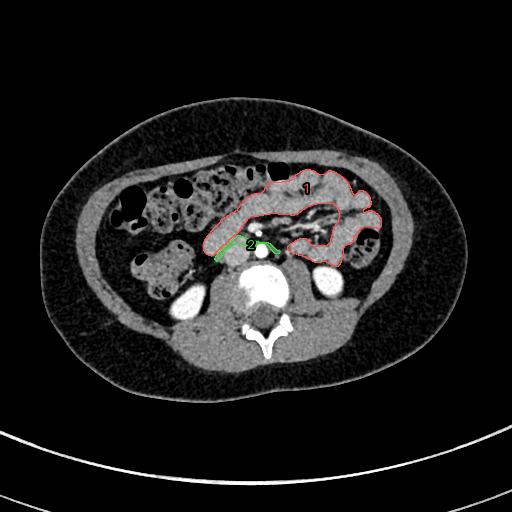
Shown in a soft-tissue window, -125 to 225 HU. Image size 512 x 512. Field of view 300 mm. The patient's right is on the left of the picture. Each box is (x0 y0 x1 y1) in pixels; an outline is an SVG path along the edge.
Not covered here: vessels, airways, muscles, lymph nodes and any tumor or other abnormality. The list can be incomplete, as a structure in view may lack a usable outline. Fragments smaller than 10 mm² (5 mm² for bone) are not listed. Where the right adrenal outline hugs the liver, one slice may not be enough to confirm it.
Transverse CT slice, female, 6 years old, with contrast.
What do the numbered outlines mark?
1: small intestine
2: duodenum
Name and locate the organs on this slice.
- Duodenum: outline M237 235L259 242H268L277 250L280 251L279 253H274L265 243H258L252 250L243 244L236 243L228 247L221 257L216 261L214 258L217 253Z
- Small intestine: outline M305 169L319 174L328 170L336 172L347 181L354 194L363 190L369 195L371 204L363 211L372 210L381 218L378 229L364 226L352 242L344 246L338 266L325 261L314 262L287 249L299 238H306L314 246L326 245L330 241L339 217L332 203L313 204L294 215L270 213L251 216L213 255L204 252L206 236L246 197L260 193L270 182L288 181Z
- Large intestine: outline M280 160L291 167L288 179L269 180L247 194L231 211L214 217L200 232H189L178 223L167 234L142 230L131 235L110 227L107 222V213L118 203V193L126 186L140 185L149 191L174 178L207 168Z; outline M175 239L185 241L193 249L195 258L179 276L178 288L173 295L166 300H157L149 296L147 292L149 283L146 280L132 276L129 263L137 253L143 251L156 253L163 249L171 240Z; (349 227 380 270)
- Right kidney: (170 283 205 319)
- Left kidney: (312 265 343 298)
- Skeleton: (240 265 288 306); outline M283 315H286L288 317L292 329L288 331L286 335L279 336L273 342L271 346V354L267 358L264 355L262 347L254 339H248L246 337L242 327L246 324L249 329L259 332L266 340L271 332L280 324V320Z
- Outer skin contour: outline M237 96L283 100L315 108L377 134L417 159L442 185L463 225L467 265L461 291L444 324L420 349L396 364L353 381L212 403L172 401L130 393L110 383L81 361L48 316L40 282L39 247L44 220L54 199L75 172L128 129L178 106Z